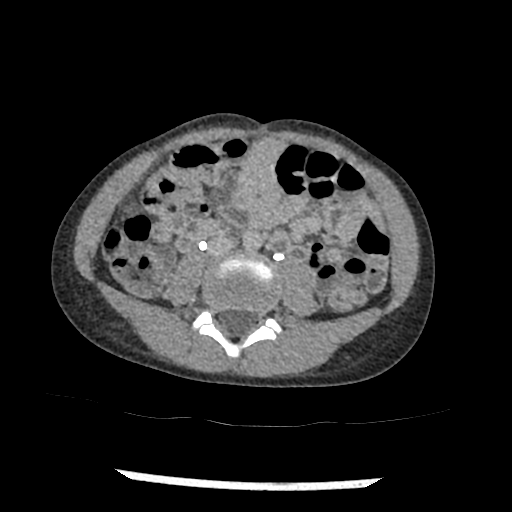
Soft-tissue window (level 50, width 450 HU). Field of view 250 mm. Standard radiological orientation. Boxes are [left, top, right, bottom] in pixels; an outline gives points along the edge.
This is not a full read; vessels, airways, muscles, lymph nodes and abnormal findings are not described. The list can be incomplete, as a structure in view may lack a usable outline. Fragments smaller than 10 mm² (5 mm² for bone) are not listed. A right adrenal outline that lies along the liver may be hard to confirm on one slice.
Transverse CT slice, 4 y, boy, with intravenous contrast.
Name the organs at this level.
Large intestine and small intestine.
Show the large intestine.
Outline 233,137 247,142 247,152 242,162 225,169 213,186 197,179 179,179 176,210 161,214 150,231 154,240 172,245 177,258 175,266 159,295 150,299 136,297 109,271 102,253 102,241 107,230 122,222 148,177 164,165 175,148 201,140; outline 351,280 359,280 363,284 368,294 367,303 363,307 353,311 337,312 329,306 327,302 327,296 334,287; 23.6 cm².
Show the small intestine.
Outline 252,136 281,138 325,150 350,163 363,176 381,206 389,233 389,262 382,290 371,294 361,279 350,278 333,285 323,299 317,298 303,268 282,252 273,252 262,234 250,226 202,239 184,254 173,243 153,236 153,226 160,217 178,211 180,180 194,180 213,188 225,171 242,164 250,149 248,139; 50.9 cm².
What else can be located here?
- Bones: outline 204,311 209,312 214,327 230,344 233,345 241,346 250,334 264,325 266,320 270,318 276,322 280,328 280,331 274,331 276,336 274,339 258,340 248,346 240,347 238,354 236,356 231,356 228,355 226,350 218,341 211,336 201,334 199,332 199,329 193,326 195,320; outline 231,260 238,260 242,262 261,262 267,267 270,277 267,279 261,278 259,275 245,265 241,265 238,267 233,266 231,269 226,267 223,270 222,265
- Skin surface: outline 220,113 257,120 302,120 328,127 389,165 414,193 431,235 433,292 427,319 418,338 407,353 385,371 353,383 314,387 259,387 198,381 159,371 102,349 80,333 60,307 51,276 53,245 64,216 82,190 106,165 130,148 190,120